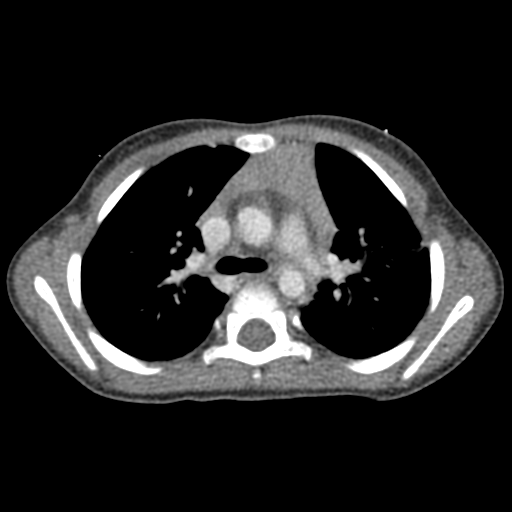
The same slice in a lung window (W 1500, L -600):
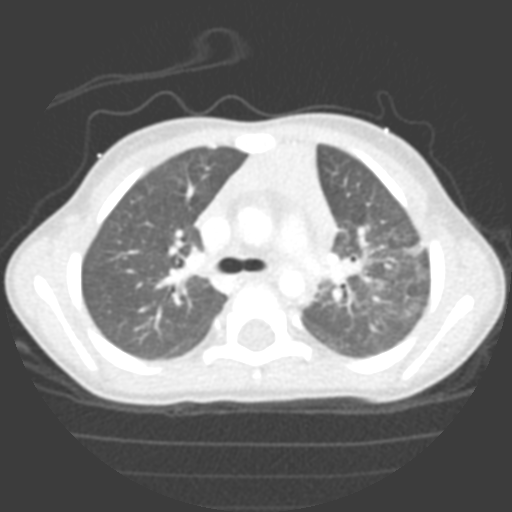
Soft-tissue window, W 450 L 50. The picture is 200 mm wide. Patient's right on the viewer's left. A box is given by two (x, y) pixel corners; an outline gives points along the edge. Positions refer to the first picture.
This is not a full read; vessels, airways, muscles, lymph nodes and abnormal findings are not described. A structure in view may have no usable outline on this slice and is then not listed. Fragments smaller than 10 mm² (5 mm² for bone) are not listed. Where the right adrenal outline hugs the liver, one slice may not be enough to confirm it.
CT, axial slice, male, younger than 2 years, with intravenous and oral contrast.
Structures:
Right lung: outline (198, 146) (231, 146) (247, 157) (195, 221) (201, 248) (193, 246) (183, 259) (183, 265) (172, 268) (161, 283) (174, 284) (182, 291) (186, 280) (196, 275) (206, 278) (227, 299) (204, 338) (189, 351) (168, 359) (143, 359) (117, 347) (95, 325) (82, 296) (82, 261) (106, 217) (137, 180) (168, 158); area 32.1 cm². Thymus at outline (285, 144) (310, 144) (312, 147) (315, 179) (336, 227) (330, 244) (322, 253) (313, 224) (303, 207) (290, 196) (273, 189) (256, 189) (243, 193) (229, 204) (224, 213) (215, 214) (197, 225) (215, 198) (253, 155) (265, 154); area 7.9 cm². The vertebral canal is at outline (251, 320) (261, 320) (266, 322) (270, 326) (275, 337) (274, 341) (271, 344) (265, 349) (258, 352) (252, 351) (246, 347) (240, 342) (238, 338) (240, 329) (245, 323). Esophagus: (255, 271)-(273, 282). Left lung at outline (320, 144) (347, 152) (378, 178) (407, 213) (419, 235) (418, 246) (426, 250) (429, 258) (429, 295) (420, 318) (395, 345) (365, 357) (351, 357) (329, 348) (317, 340) (302, 322) (302, 310) (315, 298) (321, 284) (326, 282) (331, 287) (333, 298) (339, 301) (341, 286) (350, 276) (360, 273) (367, 261) (365, 248) (362, 256) (355, 260) (341, 257) (332, 250) (339, 229) (318, 180) (316, 148) with a hole (362, 226) (366, 229) (368, 243) (364, 249) (357, 234) (357, 229); area 25.0 cm². Bone: outline (37, 276) (44, 279) (51, 289) (65, 321) (73, 332) (76, 339) (92, 360) (95, 366) (94, 369) (91, 369) (84, 362) (52, 307) (36, 291) (34, 281); (67, 253)-(80, 308); outline (91, 331) (147, 368) (158, 368) (159, 371) (150, 374) (141, 374) (115, 365) (104, 357) (96, 348) (89, 336) (89, 332); outline (137, 170) (141, 170) (138, 176) (104, 217) (98, 221) (98, 214) (107, 198) (128, 176); outline (248, 289) (256, 291) (259, 289) (269, 293) (275, 299) (276, 309) (285, 316) (286, 332) (289, 339) (310, 349) (308, 359) (303, 355) (283, 355) (255, 365) (230, 357) (215, 357) (208, 363) (204, 360) (204, 354) (207, 351) (228, 343) (227, 317) (234, 311) (238, 295) with a hole (253, 317) (264, 319) (276, 335) (274, 343) (259, 352) (252, 352) (240, 346) (235, 340) (240, 327); (236, 134)-(274, 152); outline (411, 339) (414, 341) (408, 351) (400, 359) (379, 371) (371, 373) (362, 373) (355, 371) (349, 367) (355, 362) (356, 363) (375, 357); outline (355, 150) (362, 152) (373, 160) (396, 183) (405, 198) (405, 204) (394, 195) (378, 175) (355, 152); outline (467, 295) (470, 296) (473, 300) (471, 308) (444, 333) (417, 369) (410, 376) (405, 378) (403, 376) (405, 371) (423, 353) (435, 338) (456, 304) (464, 296); outline (433, 242) (438, 243) (443, 254) (444, 279) (440, 298) (436, 306) (432, 310) (432, 278) (430, 249) (431, 244). Body surface (skin): outline (299, 115) (331, 115) (358, 120) (404, 142) (421, 158) (447, 196) (485, 241) (501, 269) (505, 291) (494, 322) (476, 347) (456, 367) (430, 385) (387, 400) (326, 396) (268, 401) (135, 403) (96, 393) (61, 367) (16, 313) (4, 279) (21, 245) (69, 200) (99, 160) (128, 136) (166, 122) (185, 119) (256, 122).